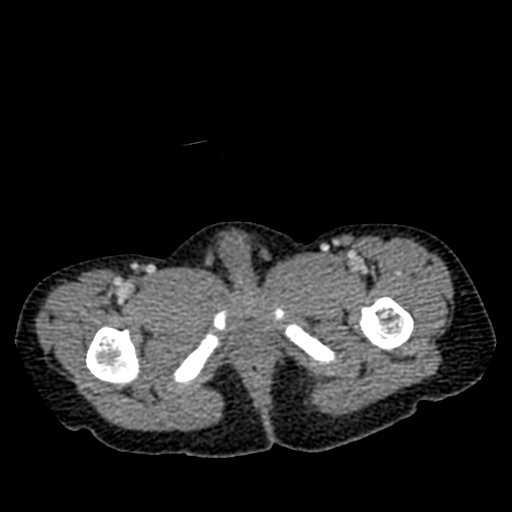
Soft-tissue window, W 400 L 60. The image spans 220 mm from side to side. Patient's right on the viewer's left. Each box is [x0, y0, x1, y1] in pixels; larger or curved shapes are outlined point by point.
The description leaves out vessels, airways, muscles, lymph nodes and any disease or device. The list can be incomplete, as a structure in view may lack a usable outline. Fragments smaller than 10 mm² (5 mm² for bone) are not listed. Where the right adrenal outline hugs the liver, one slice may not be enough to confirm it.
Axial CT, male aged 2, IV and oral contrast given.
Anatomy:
- Upper right femur: [86, 328, 137, 383]
- Upper left femur: [361, 297, 412, 348]
- Remaining bones: outline 208,334 211,334 217,338 217,344 206,358 199,372 195,377 186,382 177,381 174,375 175,372 187,357 199,347; [214, 312, 225, 329]; outline 292,324 296,325 308,335 315,338 321,344 327,347 333,353 333,359 327,362 315,359 295,343 286,334 286,328
- Body surface (skin): outline 228,221 252,222 301,239 360,223 406,225 435,236 462,263 489,316 493,344 485,367 463,391 428,403 371,435 322,451 278,448 232,457 139,454 110,447 62,421 36,386 18,347 16,330 19,315 35,286 53,272 81,261 116,254 163,254 199,230